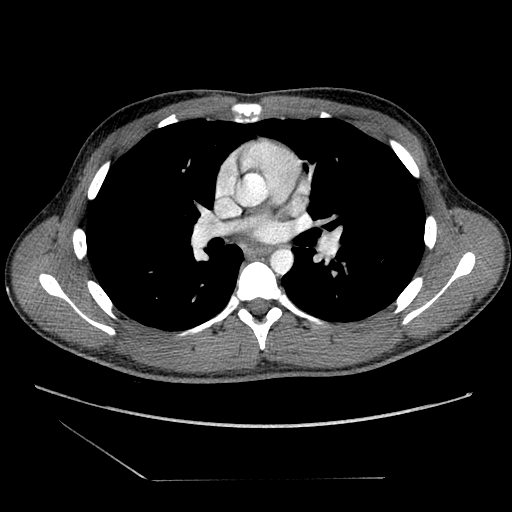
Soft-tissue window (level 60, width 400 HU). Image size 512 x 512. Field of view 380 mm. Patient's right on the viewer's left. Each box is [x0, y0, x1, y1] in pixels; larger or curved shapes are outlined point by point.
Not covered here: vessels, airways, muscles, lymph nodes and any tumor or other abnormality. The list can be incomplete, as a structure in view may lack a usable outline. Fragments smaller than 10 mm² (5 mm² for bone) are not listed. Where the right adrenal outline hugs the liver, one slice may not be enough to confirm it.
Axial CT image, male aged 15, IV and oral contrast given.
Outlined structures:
| Organ or tissue | Where |
|---|---|
| Right lung | outline 188,120 219,120 244,125 258,122 263,134 256,133 240,143 220,163 210,208 193,200 199,213 189,236 193,258 197,262 207,262 210,256 206,249 214,238 220,238 225,246 234,244 241,251 235,285 227,302 214,315 192,327 161,329 141,323 112,301 92,267 86,234 92,206 113,165 154,130 with a hole 189,157 192,161 183,174 180,170 |
| Heart | outline 257,138 270,138 288,147 300,160 309,180 305,211 312,224 280,243 257,241 242,231 224,235 214,217 216,181 223,162 239,146 |
| Spinal canal | [248, 298, 268, 315] |
| Esophagus | [250, 245, 269, 259] |
| Left lung | outline 272,118 331,118 346,122 389,148 411,175 425,216 423,251 407,284 390,303 374,313 350,321 329,321 305,311 288,296 282,277 294,265 296,256 293,250 299,247 297,237 311,228 319,229 315,242 305,247 314,250 311,260 315,264 327,266 338,261 336,256 342,246 340,237 344,225 340,223 332,229 326,227 342,213 334,212 314,219 308,212 316,162 302,159 283,141 265,135 264,122 with a hole 340,259 347,263 349,272 347,276 339,263 with a hole 331,269 338,272 334,278 329,273 |
| Bones | outline 41,274 47,274 53,277 70,301 86,317 95,322 109,326 113,329 114,333 109,334 102,329 92,325 82,317 66,300 47,292 39,281 39,276; [73, 230, 86, 258]; outline 106,163 109,163 109,165 103,180 95,196 90,198 88,196 88,189 90,184 100,168; outline 90,281 96,283 110,300 110,310 114,317 106,313 92,296 88,288 88,282; [159, 114, 176, 126]; outline 253,262 260,262 267,266 275,277 275,283 280,294 284,295 296,309 314,318 314,320 294,313 278,298 272,297 266,299 258,296 249,300 238,298 236,306 224,318 213,322 207,327 194,331 193,330 196,327 218,316 228,306 232,297 236,298 238,296 238,284 242,271 246,266; [233, 104, 260, 115]; outline 274,307 278,308 281,311 281,315 270,325 267,331 264,347 263,349 261,349 254,331 240,318 238,312 241,309 246,310 251,315 252,321 260,325 267,321 266,315; [321, 112, 328, 116]; outline 392,141 398,143 403,147 412,157 419,172 417,176 411,173 397,155 392,147; outline 416,278 420,278 422,281 419,291 403,309 397,312 396,310 398,307 398,297 405,288; outline 467,252 471,252 475,258 474,265 469,273 454,279 424,310 413,317 407,323 403,323 404,318 410,312 416,310 432,299 447,284 453,275 459,261; [424, 217, 436, 247] |
| Skin surface | outline 314,87 366,92 407,112 430,136 455,186 490,213 509,236 510,272 492,299 465,325 424,349 350,375 278,377 239,383 170,383 135,377 71,354 40,336 19,316 4,286 3,271 8,254 22,231 59,190 87,138 110,115 144,98 178,90 256,93 |